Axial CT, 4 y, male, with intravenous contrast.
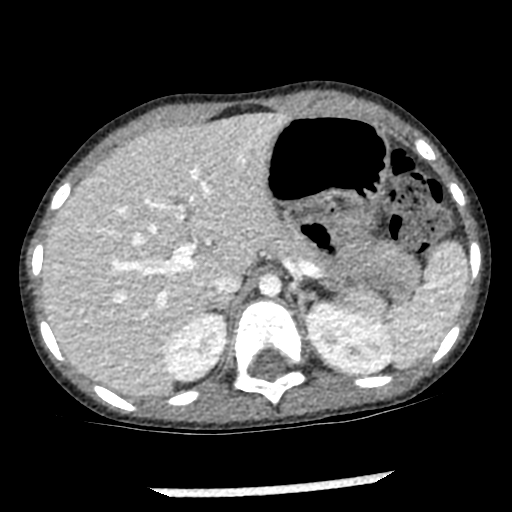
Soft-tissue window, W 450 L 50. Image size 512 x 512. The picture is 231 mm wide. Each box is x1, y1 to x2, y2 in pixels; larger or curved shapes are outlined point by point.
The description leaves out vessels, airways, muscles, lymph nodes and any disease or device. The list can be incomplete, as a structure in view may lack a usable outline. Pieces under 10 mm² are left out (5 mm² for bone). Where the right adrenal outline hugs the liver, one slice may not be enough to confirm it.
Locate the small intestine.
Outline [377, 212, 381, 213, 382, 237, 376, 245, 373, 260, 380, 270, 413, 290, 412, 297, 403, 303, 390, 301, 370, 285, 326, 289, 321, 266, 307, 257, 283, 225, 285, 221, 312, 215, 362, 223, 370, 220]; 12.0 cm².
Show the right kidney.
Outline [205, 313, 218, 314, 225, 321, 226, 335, 221, 355, 217, 362, 202, 376, 187, 381, 176, 379, 170, 374, 167, 365, 167, 349, 170, 340, 187, 322]; 6.2 cm².
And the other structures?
Spinal canal: outline [264, 347, 275, 348, 280, 351, 284, 357, 284, 371, 280, 376, 274, 379, 265, 379, 259, 377, 255, 375, 250, 369, 251, 361, 254, 355]
Liver: outline [264, 113, 290, 118, 273, 134, 264, 167, 265, 196, 275, 221, 275, 230, 249, 261, 241, 277, 219, 273, 214, 278, 219, 301, 190, 317, 169, 338, 164, 361, 172, 379, 172, 390, 164, 395, 134, 395, 112, 389, 84, 374, 62, 351, 48, 322, 42, 292, 42, 266, 48, 236, 68, 198, 105, 158, 147, 132]; 89.5 cm²
Spleen: outline [446, 241, 458, 242, 465, 254, 467, 279, 462, 306, 428, 355, 410, 367, 397, 369, 393, 367, 393, 340, 386, 327, 373, 315, 341, 305, 335, 298, 343, 290, 368, 287, 391, 306, 410, 302, 422, 288, 433, 251]; 14.2 cm²
Stomach: outline [320, 112, 367, 120, 378, 126, 387, 137, 385, 185, 376, 210, 366, 220, 322, 213, 289, 219, 279, 214, 270, 202, 266, 190, 266, 166, 275, 135, 292, 119]; 23.1 cm²
Pancreas: outline [280, 226, 298, 247, 300, 250, 299, 254, 295, 256, 285, 256, 280, 259, 276, 259, 265, 250, 265, 246]; outline [382, 242, 389, 242, 397, 246, 419, 263, 420, 272, 417, 284, 415, 286, 403, 282, 378, 265, 376, 262, 376, 253, 378, 246]; 4.0 cm²
Large intestine: outline [395, 145, 406, 148, 427, 174, 443, 184, 446, 204, 456, 216, 453, 231, 440, 239, 422, 257, 397, 245, 385, 232, 382, 199, 388, 179, 390, 156]; 11.0 cm²
Right adrenal gland: x1=219 y1=302 x2=228 y2=309
Left adrenal gland: x1=298 y1=292 x2=318 y2=318
Left kidney: outline [318, 304, 340, 306, 376, 320, 391, 340, 390, 362, 374, 373, 354, 374, 342, 371, 325, 360, 313, 345, 307, 327, 310, 311]; 9.2 cm²
Bones: x1=31 y1=245 x2=43 y2=275; x1=40 y1=321 x2=63 y2=360; x1=51 y1=183 x2=70 y2=209; x1=94 y1=386 x2=134 y2=410; x1=168 y1=391 x2=197 y2=405; outline [260, 301, 271, 301, 288, 311, 300, 336, 298, 361, 293, 361, 280, 349, 267, 342, 252, 356, 246, 368, 246, 373, 251, 378, 272, 383, 291, 372, 298, 372, 304, 377, 300, 383, 286, 389, 275, 403, 262, 393, 245, 391, 235, 386, 239, 375, 234, 348, 236, 330, 246, 308]; x1=355 y1=376 x2=391 y2=387; x1=416 y1=140 x2=435 y2=159; x1=432 y1=326 x2=459 y2=361; x1=450 y1=183 x2=464 y2=205; x1=470 y1=243 x2=480 y2=277
Skin surface: outline [305, 81, 350, 84, 400, 106, 435, 136, 471, 185, 487, 225, 490, 275, 481, 317, 460, 357, 433, 384, 402, 403, 294, 425, 183, 431, 115, 421, 80, 403, 56, 381, 41, 360, 26, 324, 20, 294, 19, 267, 24, 238, 57, 174, 96, 131, 151, 100, 184, 93, 248, 92]